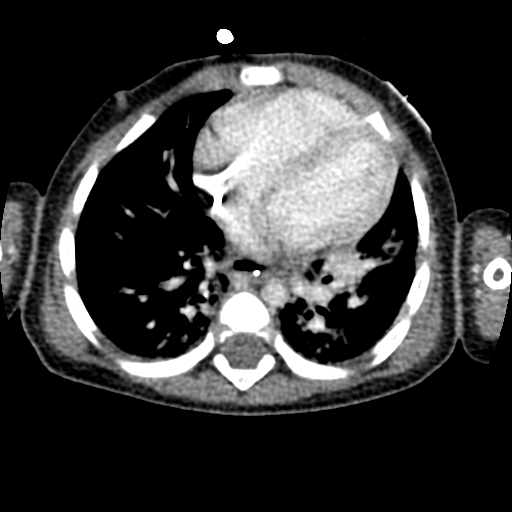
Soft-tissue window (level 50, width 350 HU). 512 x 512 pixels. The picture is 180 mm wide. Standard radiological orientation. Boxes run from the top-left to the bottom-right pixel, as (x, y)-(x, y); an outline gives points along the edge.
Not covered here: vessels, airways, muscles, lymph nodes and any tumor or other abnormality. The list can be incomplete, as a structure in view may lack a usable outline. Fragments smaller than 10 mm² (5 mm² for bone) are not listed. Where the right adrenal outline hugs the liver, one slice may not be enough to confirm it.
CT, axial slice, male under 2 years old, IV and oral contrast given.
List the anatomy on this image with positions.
[{"structure": "right lung", "location": ["outline (224, 90) (229, 92) (228, 98) (208, 114) (195, 135) (190, 175) (201, 210) (220, 232) (221, 243) (204, 243) (191, 255) (179, 249) (176, 254) (182, 259) (181, 271) (158, 280) (145, 291) (126, 285) (117, 290) (144, 304) (154, 292) (172, 293) (192, 282) (200, 270) (201, 277) (194, 289) (176, 309) (189, 326) (195, 326) (197, 333) (191, 337) (186, 329) (178, 337) (180, 347) (174, 353) (165, 349) (172, 342) (168, 332) (150, 350) (130, 351) (115, 342) (97, 324) (82, 297) (76, 263) (76, 236) (82, 213) (104, 169) (171, 107) (193, 96) with a hole (172, 147) (176, 159) (174, 177) (182, 193) (180, 196) (161, 177) (168, 168) (161, 160) (161, 154) (164, 149)"]},
{"structure": "heart", "location": ["outline (282, 84) (320, 88) (343, 101) (389, 144) (397, 169) (383, 210) (360, 235) (330, 249) (267, 258) (232, 242) (202, 209) (194, 188) (192, 160) (199, 131) (212, 112) (240, 92)"]},
{"structure": "spinal canal", "location": ["outline (240, 332) (247, 332) (254, 335) (262, 342) (264, 346) (264, 354) (262, 359) (256, 364) (246, 368) (237, 367) (229, 362) (225, 357) (223, 351) (226, 342) (231, 337)"]},
{"structure": "esophagus", "location": ["outline (245, 251) (276, 265) (274, 272) (263, 282) (259, 284) (254, 284) (246, 279) (234, 276) (230, 273) (230, 261) (235, 256)"]},
{"structure": "left lung", "location": ["outline (400, 173) (406, 177) (411, 192) (417, 246) (413, 278) (396, 316) (369, 348) (354, 357) (321, 362) (297, 351) (281, 330) (281, 310) (299, 299) (310, 306) (323, 307) (338, 296) (345, 296) (352, 307) (360, 302) (358, 287) (379, 260) (362, 251) (359, 244) (386, 210) with a hole (314, 314) (321, 315) (325, 321) (319, 332) (312, 332) (306, 326)"]},
{"structure": "skeleton", "location": ["(59, 228)-(74, 275)", "(65, 286)-(96, 343)", "(73, 164)-(97, 213)", "outline (144, 115) (151, 116) (154, 119) (152, 123) (129, 143) (120, 149) (117, 149) (118, 145) (123, 138)", "outline (209, 333) (211, 333) (213, 337) (212, 347) (202, 358) (185, 371) (169, 376) (146, 377) (133, 374) (122, 366) (122, 362) (154, 363) (176, 359) (197, 348) (206, 339)", "outline (219, 354) (225, 358) (228, 365) (232, 369) (254, 370) (258, 366) (259, 362) (266, 355) (271, 356) (274, 362) (273, 365) (250, 386) (245, 389) (240, 389) (216, 366) (214, 358)", "outline (241, 292) (247, 292) (253, 295) (267, 310) (269, 320) (258, 330) (260, 332) (266, 332) (268, 336) (267, 338) (262, 335) (258, 335) (255, 332) (235, 331) (230, 335) (227, 335) (223, 340) (220, 339) (223, 332) (231, 329) (226, 323) (221, 321) (220, 313) (225, 303) (234, 295)", "(241, 67)-(279, 84)", "outline (278, 335) (294, 353) (303, 359) (321, 366) (338, 368) (343, 370) (346, 373) (345, 375) (343, 377) (331, 379) (319, 379) (306, 377) (296, 373) (288, 365) (275, 346) (275, 338)", "(366, 112)-(389, 139)", "(373, 318)-(409, 363)", "(407, 263)-(429, 314)", "(412, 179)-(429, 247)", "(483, 257)-(510, 289)"]},
{"structure": "outer skin contour", "location": ["outline (249, 50) (330, 55) (382, 78) (412, 104) (427, 125) (455, 193) (457, 218) (461, 220) (481, 208) (510, 215) (511, 282) (507, 300) (510, 311) (487, 362) (468, 356) (458, 341) (449, 360) (441, 367) (415, 385) (385, 397) (305, 413) (223, 415) (167, 407) (91, 387) (56, 374) (41, 361) (25, 335) (20, 312) (17, 310) (10, 314) (1, 306) (0, 229) (4, 208) (1, 202) (11, 184) (28, 182) (43, 194) (55, 167) (76, 135) (96, 109) (113, 94) (178, 62) (202, 55) (230, 55)"]}]